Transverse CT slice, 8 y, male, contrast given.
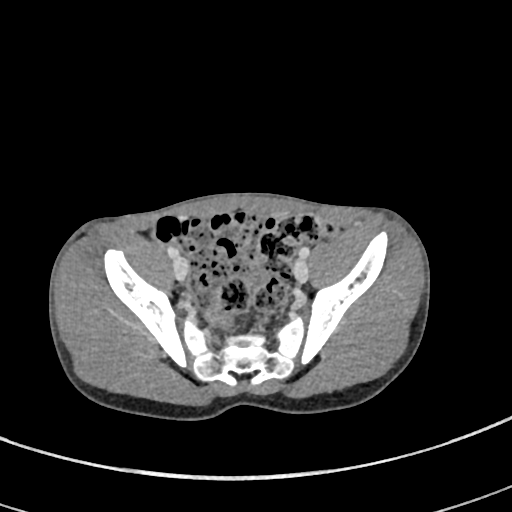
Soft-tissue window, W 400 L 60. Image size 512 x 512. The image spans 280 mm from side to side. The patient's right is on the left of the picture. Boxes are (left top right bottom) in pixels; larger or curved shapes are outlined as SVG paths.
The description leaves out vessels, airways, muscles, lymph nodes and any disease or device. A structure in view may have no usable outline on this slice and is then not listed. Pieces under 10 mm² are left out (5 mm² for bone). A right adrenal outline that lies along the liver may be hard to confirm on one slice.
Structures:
Small bowel: outline M239 209L277 219L272 229H264L257 234L256 280L250 287L245 276L228 275L216 286L209 308L202 314L190 294L187 257L175 246L156 242L149 234L150 227L163 215L208 216Z; area 20.1 cm². Large bowel: outline M299 212L315 213L336 225L338 231L297 248L291 260L292 274L285 304L272 314H261L250 307L235 316V325L231 330L210 325L207 322L208 314L222 282L239 275L246 280L250 290L255 286L259 275L258 235L273 230L282 217Z; area 17.9 cm². Bone: outline M109 250L121 251L130 267L145 282L166 295L174 313L175 328L183 348L184 365H179L164 350L144 323L112 289L104 265V257Z; outline M382 232L387 237V244L379 273L350 304L311 359L305 363L302 361V341L292 358L291 370L283 377L254 383L252 380L259 373L257 369L231 370L229 374L235 381L231 385L218 379H202L196 374L195 356L184 339L187 321L203 334L207 351L216 357H221L228 340L237 336L259 337L263 341L262 347L274 353L280 346L279 332L296 318L301 320L305 331L317 293L343 279L370 242Z. The body surface (skin) is at outline M232 192H267L348 207L373 206L398 214L419 237L429 264L427 319L411 360L368 401L324 413H281L239 406L199 421H170L110 409L83 395L62 368L48 315L52 268L66 241L81 226L98 218L164 210L192 198Z.